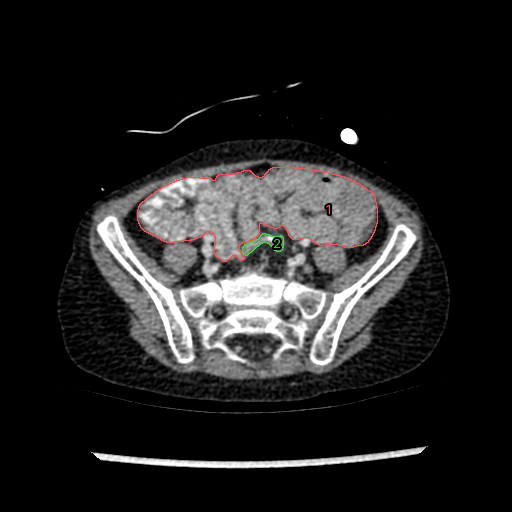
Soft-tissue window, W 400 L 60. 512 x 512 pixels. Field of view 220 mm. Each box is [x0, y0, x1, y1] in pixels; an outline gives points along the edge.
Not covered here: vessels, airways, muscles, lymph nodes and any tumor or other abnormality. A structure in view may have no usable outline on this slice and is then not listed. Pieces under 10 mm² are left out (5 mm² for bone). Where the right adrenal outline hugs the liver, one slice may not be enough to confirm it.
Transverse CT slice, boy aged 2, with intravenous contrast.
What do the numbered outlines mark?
1: small intestine
2: large intestine
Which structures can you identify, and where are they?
Small intestine: outline 272,167 328,172 354,180 371,191 377,207 377,223 371,238 365,244 353,247 319,245 308,237 292,239 282,225 273,228 260,223 259,234 239,245 244,259 233,255 222,261 214,253 215,237 209,231 195,239 166,242 144,231 138,223 139,204 171,182 186,177 210,177 214,180 218,174 234,174 243,170 250,170 261,177
Large intestine: [242, 233, 283, 255]
Bones: outline 108,216 113,216 117,220 123,238 141,265 156,281 171,291 175,304 191,335 192,351 190,353 193,358 190,361 181,362 178,360 169,343 164,323 154,301 142,284 113,254 98,232 98,225; outline 250,274 284,280 285,286 294,282 325,294 325,299 321,310 312,318 304,317 302,309 283,296 272,306 235,304 223,298 217,300 211,309 205,311 205,318 211,316 219,322 233,312 254,309 270,311 281,321 275,327 283,337 265,331 239,331 226,337 225,347 242,361 232,359 222,348 213,349 204,344 198,327 199,320 193,318 184,306 180,292 210,282 221,287 222,280 235,280; [274, 341, 294, 358]; [291, 322, 306, 342]; outline 400,224 411,231 415,236 414,241 407,252 371,285 353,305 339,333 331,359 322,365 315,363 310,355 312,345 325,321 334,295 352,286 366,274 379,259 396,227
Skin surface: outline 248,138 291,138 342,148 399,187 417,204 445,265 449,309 439,341 415,369 380,385 305,401 221,404 176,399 121,387 89,374 70,357 60,330 57,300 72,241 86,211 106,194 186,153 217,142